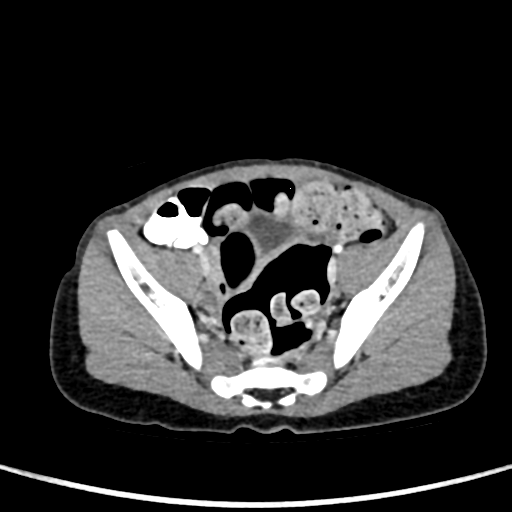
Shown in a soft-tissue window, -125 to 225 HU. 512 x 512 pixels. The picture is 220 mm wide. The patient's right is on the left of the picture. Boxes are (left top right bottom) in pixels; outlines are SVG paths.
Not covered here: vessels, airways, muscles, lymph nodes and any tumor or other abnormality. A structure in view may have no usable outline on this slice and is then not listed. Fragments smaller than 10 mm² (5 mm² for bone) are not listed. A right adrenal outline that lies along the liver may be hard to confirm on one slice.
Transverse CT slice, girl, 3 years old, contrast given.
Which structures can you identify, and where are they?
| Label | Position |
|---|---|
| Large intestine | outline M260 176L307 178L353 185L378 204L387 223V233L378 241L368 244L342 242L332 246L327 269L331 301L325 328L307 348L275 364L249 361L225 336L220 323L211 240L205 246L195 244L186 249L174 248L149 242L141 231L150 213L184 186L213 187L222 182Z with a hole M258 207L291 218L300 229L298 237L288 247L265 262L257 259L255 243L241 227L249 212Z; about 45.2 cm² on this slice |
| Urinary bladder | outline M255 210H262L276 216L287 218L291 220L298 229V233L294 239L274 254L262 260L260 259L258 245L255 239L243 227L245 220Z; about 3.2 cm² on this slice |
| Gonad (ovary) | (197 284 217 315) |
| Skeleton | outline M112 231L118 232L123 237L147 272L186 306L201 355V362L198 366L191 365L184 358L126 283L109 241V233Z; outline M258 366L281 368L298 374L319 372L324 375L325 383L317 392L301 393L294 402L289 403H280V400L288 397L295 391L289 386L251 387L244 391L253 400L268 402L270 405L265 408L261 405H249L245 402L242 404L235 395L229 397L222 396L212 386L214 379L219 376H236Z; outline M415 226H421L423 236L415 266L407 282L353 355L342 365H337L334 361V352L346 309L352 299L369 287L389 265Z |
| Outer skin contour | outline M248 158H305L332 164L421 200L443 217L477 285L487 334L483 373L473 392L462 403L419 419L333 433H188L102 417L78 407L62 393L52 374L48 353L52 308L60 283L86 229L103 212L153 188L215 164Z |